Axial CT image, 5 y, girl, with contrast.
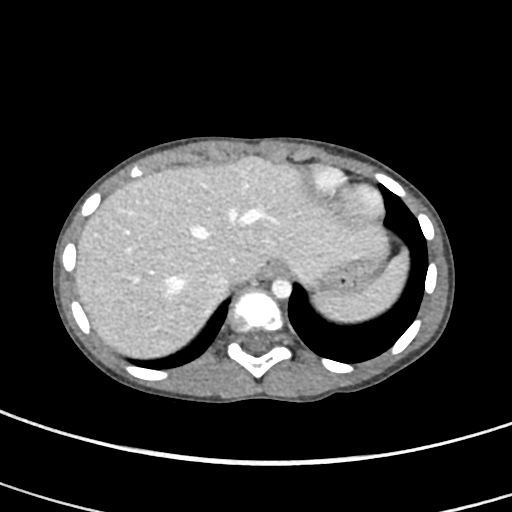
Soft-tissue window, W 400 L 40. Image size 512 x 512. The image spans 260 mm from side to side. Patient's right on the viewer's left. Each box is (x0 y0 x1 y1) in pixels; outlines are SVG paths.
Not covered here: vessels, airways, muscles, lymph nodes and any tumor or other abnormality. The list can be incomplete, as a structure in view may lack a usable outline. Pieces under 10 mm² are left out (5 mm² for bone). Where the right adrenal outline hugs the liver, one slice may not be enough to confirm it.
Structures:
[{"structure": "liver", "location": ["outline M245 156L294 168L305 196L338 224L351 229L379 225L389 247L387 256L383 259L365 256L337 263L325 270L312 287L301 282L284 259L275 257L265 260L251 277L239 283H231L223 273L210 272L204 283L217 303L180 346L161 355L140 357L122 353L105 344L88 319L77 283L79 238L88 220L108 197L135 180L171 170L225 166Z"]},
{"structure": "right lung", "location": ["outline M223 310L224 317L217 332L211 340V342L196 357L184 363L174 365L172 367L146 366L143 364L157 362L160 360H167L179 354H183L201 338L214 319Z"]},
{"structure": "vertebral canal", "location": ["(245 332 268 355)"]},
{"structure": "esophagus", "location": ["(259 260 286 279)"]},
{"structure": "left lung", "location": ["outline M383 189L403 203L417 221L425 240L427 268L419 306L405 330L385 350L362 361L331 359L312 349L294 328L288 314L290 297L296 289H300L305 304L317 322L332 332L339 331L342 334L361 332L381 324L396 311L412 278V250L408 242L386 222L388 211Z"]},
{"structure": "heart", "location": ["outline M312 164L331 166L344 173L352 181L368 184L375 188L384 204L382 218L373 224L356 227L340 223L322 210L309 198L299 176L303 166Z"]},
{"structure": "spleen", "location": ["outline M404 248L408 259L405 280L396 297L380 312L354 321H340L329 317L317 306V297L347 298L359 294L382 274Z"]},
{"structure": "stomach", "location": ["(316 258 383 296)"]},
{"structure": "bone", "location": ["(63 244 75 269)", "(72 303 89 331)", "(82 194 99 214)", "(128 367 165 379)", "outline M232 344H236L245 353L254 357L262 356L275 348H284L288 351L289 355L286 358L274 363L261 375L256 376L230 356L228 348Z", "(235 292 280 329)", "(323 360 350 372)", "(377 174 403 195)", "(393 322 419 352)", "(418 215 433 238)", "(426 265 435 292)"]},
{"structure": "body surface (skin)", "location": ["outline M202 136L292 137L328 142L374 158L412 185L439 217L453 260L452 306L447 323L435 343L416 360L369 387L315 401H181L138 391L98 368L73 341L56 305L53 261L62 226L85 191L120 162L158 144Z"]}]